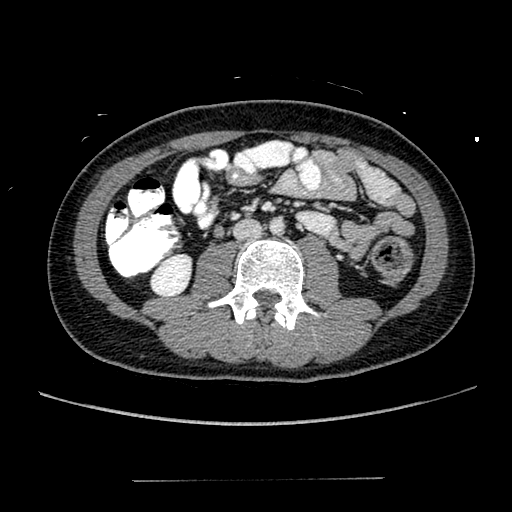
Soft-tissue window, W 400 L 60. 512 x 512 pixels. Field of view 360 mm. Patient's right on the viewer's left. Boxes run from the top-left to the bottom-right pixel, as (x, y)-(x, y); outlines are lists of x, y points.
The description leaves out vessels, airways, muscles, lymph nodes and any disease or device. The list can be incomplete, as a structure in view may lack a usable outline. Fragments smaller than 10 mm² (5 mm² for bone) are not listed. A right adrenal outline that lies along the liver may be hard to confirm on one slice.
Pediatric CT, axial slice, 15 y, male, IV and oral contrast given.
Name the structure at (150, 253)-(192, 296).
Right kidney.
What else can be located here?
- Large intestine: outline (144, 175) (154, 176) (161, 182) (166, 201) (183, 218) (184, 244) (181, 249) (166, 256) (147, 271) (125, 277) (116, 270) (108, 255) (106, 219) (113, 202) (124, 198) (132, 183); (371, 237)-(419, 287)
- Small intestine: outline (276, 139) (314, 151) (335, 152) (351, 148) (360, 152) (371, 166) (384, 172) (412, 197) (416, 208) (409, 220) (412, 232) (402, 234) (391, 230) (384, 233) (369, 245) (361, 257) (353, 259) (296, 219) (296, 212) (313, 209) (335, 217) (340, 223) (348, 219) (366, 226) (387, 212) (387, 206) (367, 196) (353, 171) (351, 176) (356, 184) (356, 197) (352, 201) (340, 201) (294, 197) (270, 191) (280, 175) (290, 168) (288, 165) (268, 168) (263, 179) (242, 185) (229, 184) (221, 171) (201, 165) (199, 180) (211, 190) (221, 210) (211, 227) (201, 229) (195, 217) (182, 211) (175, 203) (172, 197) (174, 181) (190, 157) (214, 148) (232, 154); (240, 197)-(260, 213)
- Bones: outline (260, 239) (272, 239) (292, 246) (301, 259) (303, 276) (300, 292) (304, 303) (313, 313) (300, 312) (291, 329) (281, 325) (275, 318) (275, 306) (282, 298) (273, 288) (263, 287) (253, 293) (257, 302) (255, 315) (241, 323) (237, 322) (229, 304) (212, 307) (209, 305) (226, 296) (234, 288) (240, 254) (249, 243)
- Skin surface: outline (240, 100) (301, 100) (371, 116) (404, 135) (441, 170) (465, 212) (473, 242) (475, 271) (463, 313) (437, 344) (404, 361) (357, 375) (286, 384) (177, 379) (137, 373) (99, 361) (73, 341) (52, 303) (47, 260) (56, 214) (76, 176) (107, 145) (147, 121) (182, 108)